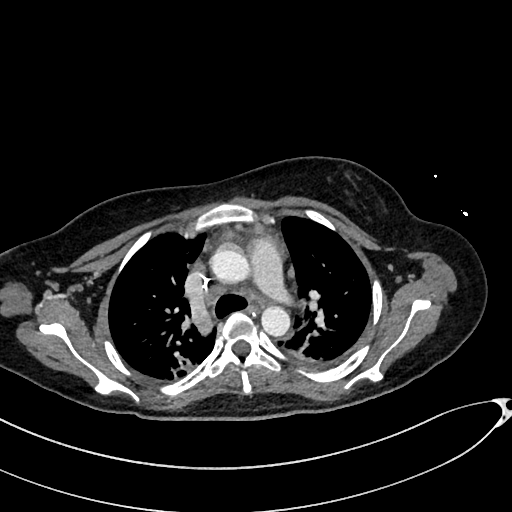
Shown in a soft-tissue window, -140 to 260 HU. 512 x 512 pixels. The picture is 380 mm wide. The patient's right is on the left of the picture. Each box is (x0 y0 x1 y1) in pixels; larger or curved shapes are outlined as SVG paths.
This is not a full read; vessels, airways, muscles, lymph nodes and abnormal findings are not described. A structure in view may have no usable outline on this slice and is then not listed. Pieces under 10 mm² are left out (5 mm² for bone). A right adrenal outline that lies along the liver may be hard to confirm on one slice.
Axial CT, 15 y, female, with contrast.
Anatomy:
- Right lung: outline M167 233L178 234L186 240L204 235L200 252L186 265L183 297L189 305V312L183 316L179 327L182 334L194 327L201 336L213 334L214 338L211 350L200 362L192 361L176 350L173 353L176 363L169 369L171 377L160 378L139 371L123 358L112 338L108 310L116 280L130 259L149 241Z with a hole M176 306L180 309L176 314L165 311L166 308L172 311Z
- Thymus: (209 226 242 244)
- Vertebral canal: (232 339 250 356)
- Esophagus: (245 304 260 319)
- Left lung: outline M290 216L310 220L337 234L353 251L369 281L371 300L363 329L345 350L329 359L321 355L313 357L306 351L310 339L322 335L320 330L331 329L324 320L322 295L316 289H310L305 296L298 293L294 263L282 232V222Z; outline M309 324H311L313 328L305 335V338L301 344L296 347L291 346L289 342L299 331Z
- Left breast: outline M339 163L351 165L359 170L380 191L389 205L390 212L387 217L377 223L366 222L328 191L323 183L324 173L331 166Z
- Bone: outline M52 323H58L63 326L72 347L82 359L101 372L107 378L117 382L130 390L138 399L136 400L129 393L118 389H113L108 393H101L97 391L95 388L99 383V379L96 374L72 353L68 345L62 338L55 334H45L39 329V327L42 324L49 325Z; outline M107 341L112 345L123 366L129 372L128 374H125L120 371L111 362L105 349V342Z; outline M147 233L150 234L148 239L131 255L120 269V266L126 254L132 246L143 235Z; outline M235 313L247 316L254 325L257 336L259 337L260 332H263L280 352L282 358L268 351L262 345H258L265 354L278 364L279 369H270L261 364L245 366L251 346L247 341L240 338L230 347L239 360L237 364L229 361L218 374L213 377L206 375L192 386L175 395L163 392L162 388L183 379L212 352L216 341L222 334L224 325Z; outline M224 204L240 206L251 211L252 219L230 220L205 225L198 229L196 228L200 217L214 208Z; (242 371 251 392); outline M366 346L368 347L367 352L359 364L349 373L339 379L328 382L316 381L300 371L307 374H316L336 368L357 351Z; outline M308 211H314L323 216L334 228L332 229L323 223L312 219L306 213Z; outline M417 299L429 300L430 306L425 309H419L414 313L409 321L407 331L403 337L384 355L379 365V372L382 375V377L375 381L368 377H361L346 388V384L352 379L374 366L383 353L401 335L406 322L410 316L412 304Z; (373 282 382 323)
- Body surface (skin): outline M307 156L340 158L369 169L392 186L416 216L454 230L477 254L487 285L481 317L465 341L427 373L380 397L325 413H298L253 421H158L85 407L0 368L1 252L50 234L89 208L122 194L207 184L273 162Z